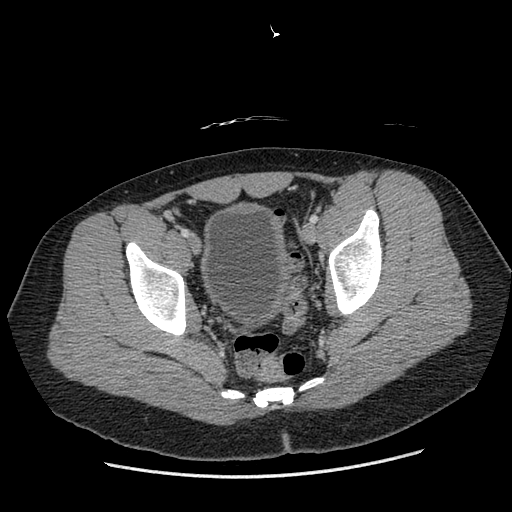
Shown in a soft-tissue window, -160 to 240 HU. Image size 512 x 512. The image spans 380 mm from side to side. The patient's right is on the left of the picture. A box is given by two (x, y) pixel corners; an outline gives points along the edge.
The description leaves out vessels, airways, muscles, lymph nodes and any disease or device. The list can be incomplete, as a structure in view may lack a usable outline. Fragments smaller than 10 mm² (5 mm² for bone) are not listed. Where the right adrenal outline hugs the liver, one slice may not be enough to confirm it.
CT, axial slice, male, 16 years old, with intravenous contrast.
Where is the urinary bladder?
Outline (244, 206) (262, 207) (273, 214) (281, 233) (285, 262) (284, 287) (278, 305) (265, 318) (253, 321) (240, 319) (219, 304) (210, 293) (203, 273) (206, 231) (210, 220) (224, 210).
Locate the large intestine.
Outline (277, 204) (285, 209) (293, 225) (304, 259) (304, 316) (297, 332) (282, 339) (271, 353) (233, 352) (232, 342) (236, 334) (248, 330) (270, 332) (286, 305) (289, 290) (289, 263) (282, 230) (273, 210).
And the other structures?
Rectum: (235, 349)-(307, 382)
Bones: outline (130, 242) (138, 246) (154, 263) (175, 271) (181, 276) (184, 283) (186, 323) (182, 333) (176, 335) (160, 329) (138, 307) (132, 289) (130, 265) (126, 254) (126, 248); (221, 390)-(243, 398); (254, 388)-(293, 407); (300, 378)-(323, 390); outline (369, 209) (373, 210) (378, 218) (377, 229) (381, 249) (379, 279) (367, 301) (351, 313) (345, 314) (337, 306) (329, 269) (329, 256) (339, 244) (357, 231)
Skin surface: outline (249, 148) (314, 148) (367, 154) (433, 170) (458, 189) (511, 268) (510, 293) (499, 332) (475, 385) (454, 403) (386, 439) (339, 451) (284, 455) (254, 463) (187, 463) (123, 447) (62, 419) (32, 379) (10, 325) (10, 307) (44, 234) (65, 215) (122, 182) (185, 160)